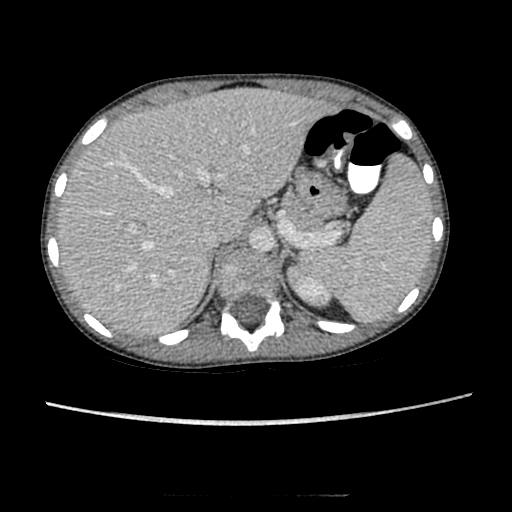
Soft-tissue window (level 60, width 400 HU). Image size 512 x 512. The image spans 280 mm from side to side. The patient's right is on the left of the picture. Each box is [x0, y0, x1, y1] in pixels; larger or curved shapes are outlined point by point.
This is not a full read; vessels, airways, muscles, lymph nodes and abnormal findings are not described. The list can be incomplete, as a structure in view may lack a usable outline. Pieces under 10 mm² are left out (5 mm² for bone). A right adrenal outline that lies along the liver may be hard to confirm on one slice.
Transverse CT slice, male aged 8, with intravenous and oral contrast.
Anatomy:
Liver at outline 234,88 265,89 331,100 346,108 327,113 315,121 305,135 295,165 279,189 258,202 237,234 213,247 205,291 185,320 170,330 156,333 131,333 108,326 77,299 60,262 59,215 72,170 84,151 118,114 135,107. Spinal canal: [232, 297, 270, 325]. Left adrenal gland: [279, 244, 296, 266]. Left kidney: [287, 264, 331, 306]. Pancreas at outline 293,200 295,200 318,216 324,222 324,224 315,229 299,229 293,223 288,212 288,205. Stomach at [293, 167, 349, 219]. Spleen at outline 393,153 409,158 425,182 431,201 430,240 423,267 413,286 384,317 361,321 351,315 324,280 300,262 299,256 308,249 346,245 355,223 380,188 388,158. Large intestine at outline 348,109 383,122 404,145 402,150 384,158 376,186 366,193 354,192 346,175 315,167 303,155 314,126 320,120. Bones: [48, 238, 58, 265]; [54, 174, 67, 196]; [82, 119, 106, 144]; [84, 314, 110, 336]; [160, 330, 187, 344]; outline 269,301 276,302 280,308 279,318 283,325 283,331 279,336 277,336 274,332 272,335 267,335 260,341 257,347 251,351 239,338 233,338 227,333 222,333 221,322 222,316 225,313 229,314 236,321 237,325 241,329 249,334 253,334 256,330 258,330 266,323 265,317 272,306 271,302; [319, 321, 353, 333]; [392, 120, 411, 139]; [398, 289, 418, 311]; [423, 164, 433, 183]; [432, 218, 442, 241]. Skin surface: outline 224,73 309,74 342,79 383,98 415,125 441,174 449,214 449,237 433,291 405,324 364,347 329,359 171,371 104,349 83,334 66,315 46,275 40,245 46,189 63,152 91,116 140,85 164,78.